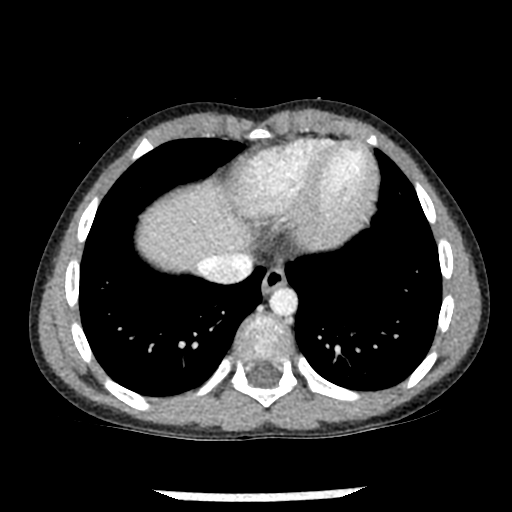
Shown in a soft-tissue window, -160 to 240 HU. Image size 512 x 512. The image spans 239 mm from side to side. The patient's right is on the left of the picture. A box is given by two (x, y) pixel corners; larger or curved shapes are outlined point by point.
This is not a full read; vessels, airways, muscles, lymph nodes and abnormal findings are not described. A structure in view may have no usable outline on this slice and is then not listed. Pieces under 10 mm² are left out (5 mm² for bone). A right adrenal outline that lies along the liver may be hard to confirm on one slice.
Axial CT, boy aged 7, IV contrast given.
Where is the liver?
Outline (203, 180) (219, 181) (237, 217) (263, 237) (263, 244) (254, 255) (255, 261) (240, 251) (202, 257) (196, 262) (196, 268) (204, 279) (190, 272) (167, 272) (150, 266) (137, 249) (140, 214) (162, 196).
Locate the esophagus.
Outline (273, 267) (279, 268) (281, 270) (288, 284) (286, 286) (281, 286) (277, 288) (268, 296) (265, 296) (262, 293) (262, 280) (270, 268).
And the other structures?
- Right lung: outline (194, 138) (237, 142) (240, 149) (210, 173) (173, 183) (152, 197) (134, 216) (129, 234) (131, 251) (135, 259) (156, 276) (176, 280) (188, 276) (220, 286) (235, 286) (260, 267) (264, 270) (259, 282) (261, 299) (238, 323) (221, 360) (199, 384) (176, 393) (150, 395) (119, 383) (96, 358) (82, 324) (80, 267) (96, 213) (118, 179) (137, 160) (159, 146) with a hole (222, 309) (226, 315) (209, 332) (207, 329) (221, 317) (219, 312) with a hole (179, 339) (188, 342) (184, 349) (186, 367) (182, 376) (181, 351) (175, 347)
- Heart: outline (317, 137) (329, 140) (353, 138) (365, 144) (377, 162) (379, 186) (376, 209) (367, 227) (335, 249) (304, 252) (282, 231) (261, 231) (245, 224) (232, 203) (225, 177) (229, 164) (255, 144)
- Spinal canal: outline (260, 361) (269, 362) (279, 369) (280, 376) (272, 385) (261, 387) (251, 382) (248, 378) (246, 374) (248, 368) (252, 364)
- Left lung: outline (377, 152) (384, 154) (399, 169) (417, 197) (437, 249) (441, 302) (431, 342) (411, 371) (386, 387) (355, 389) (323, 377) (302, 352) (296, 338) (300, 298) (288, 280) (286, 269) (301, 259) (341, 256) (372, 228) (382, 185) with a hole (334, 343) (342, 347) (342, 353) (350, 359) (351, 368) (341, 356) (333, 366) (330, 363)
- Bones: outline (72, 261) (75, 261) (78, 265) (79, 279) (77, 298) (75, 303) (71, 306) (65, 297) (65, 273) (68, 265); (71, 323)-(90, 361); (77, 198)-(97, 241); outline (108, 380) (139, 395) (148, 405) (148, 407) (142, 410) (136, 409) (117, 398) (106, 387) (105, 383); (133, 139)-(152, 158); outline (224, 360) (227, 360) (229, 362) (229, 369) (226, 374) (209, 391) (204, 394) (198, 395) (198, 392) (213, 377); outline (285, 359) (290, 364) (291, 372) (296, 380) (296, 383) (289, 391) (275, 399) (269, 405) (264, 406) (255, 398) (235, 388) (232, 379) (236, 372) (238, 362) (241, 364) (243, 368) (245, 378) (249, 386) (253, 388) (273, 389) (279, 385) (279, 381) (283, 375); (250, 129)-(269, 137); outline (300, 358) (303, 358) (319, 376) (336, 386) (353, 392) (357, 395) (357, 397) (353, 400) (341, 400) (313, 391) (306, 377) (300, 371) (298, 366); (369, 137)-(375, 143); (408, 352)-(436, 387); (416, 184)-(435, 222); (438, 240)-(453, 278); (439, 296)-(454, 331)
- Skin surface: outline (302, 99) (342, 102) (387, 123) (422, 156) (458, 205) (479, 247) (489, 292) (487, 327) (471, 363) (440, 396) (400, 421) (334, 437) (232, 441) (181, 439) (116, 427) (76, 407) (54, 388) (37, 364) (29, 336) (29, 312) (43, 252) (80, 183) (126, 131) (167, 108) (196, 102) (260, 107)